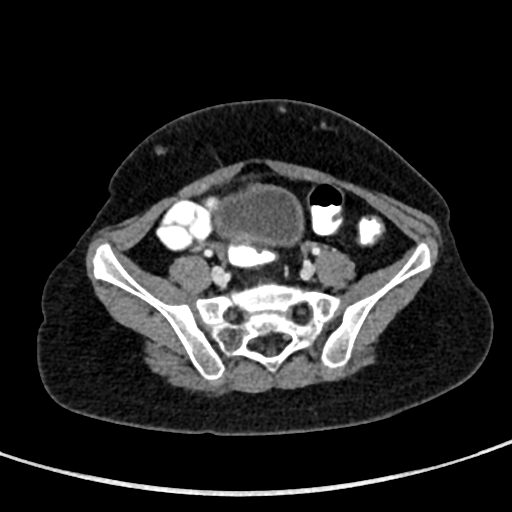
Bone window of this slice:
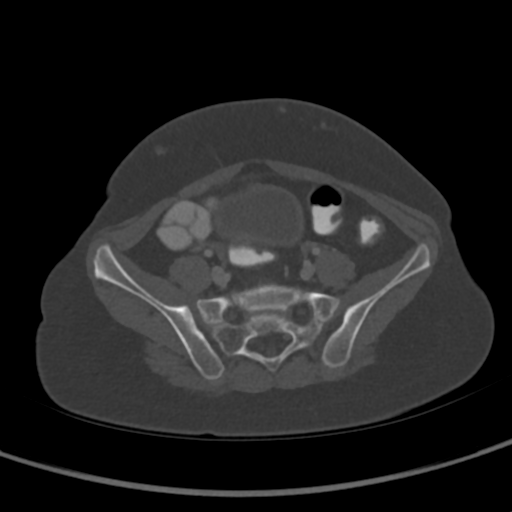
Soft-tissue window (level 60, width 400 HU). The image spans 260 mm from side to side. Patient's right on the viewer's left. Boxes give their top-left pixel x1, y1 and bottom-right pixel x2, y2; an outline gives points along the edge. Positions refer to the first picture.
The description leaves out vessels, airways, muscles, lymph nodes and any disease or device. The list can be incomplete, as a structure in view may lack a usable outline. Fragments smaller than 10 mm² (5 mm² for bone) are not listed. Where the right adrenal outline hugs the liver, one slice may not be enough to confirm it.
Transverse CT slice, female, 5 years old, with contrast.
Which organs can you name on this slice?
Small bowel, bladder, large bowel and gonad.
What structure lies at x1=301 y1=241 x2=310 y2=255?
Gonad.
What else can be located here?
Small bowel: outline [210, 195, 216, 196, 219, 199, 219, 203, 211, 216, 213, 224, 211, 233, 204, 239, 179, 250, 172, 250, 167, 247, 156, 234, 156, 228, 166, 211, 175, 202, 182, 199, 191, 200, 202, 206, 202, 200]
Bladder: outline [266, 186, 282, 188, 296, 198, 302, 214, 302, 229, 298, 238, 290, 244, 272, 245, 223, 235, 216, 227, 216, 213, 221, 203, 236, 193]
Large bowel: outline [231, 240, 265, 246, 276, 251, 278, 253, 277, 258, 268, 263, 254, 267, 244, 268, 232, 265, 229, 263, 227, 257, 227, 245]; outline [321, 182, 328, 182, 336, 186, 343, 192, 344, 196, 344, 209, 341, 226, 336, 233, 331, 235, 318, 234, 313, 230, 310, 209, 307, 202, 307, 196, 311, 188, 315, 184]; outline [366, 214, 379, 216, 383, 221, 385, 229, 385, 232, 381, 239, 374, 245, 368, 247, 359, 245, 355, 235, 356, 221, 361, 216]
Bone: outline [104, 244, 110, 247, 115, 258, 128, 275, 154, 298, 167, 305, 186, 305, 189, 308, 196, 327, 203, 334, 223, 366, 219, 377, 208, 379, 200, 372, 172, 325, 157, 308, 122, 287, 94, 275, 93, 260, 96, 250]; outline [264, 285, 292, 288, 302, 293, 319, 292, 339, 301, 311, 345, 293, 350, 273, 373, 266, 371, 260, 361, 245, 355, 226, 356, 212, 335, 213, 325, 204, 321, 196, 304, 198, 300, 225, 297, 232, 292, 239, 294] with a hole [303, 299, 314, 309, 314, 316, 306, 326, 301, 327, 288, 321, 285, 311, 290, 304] with a hole [238, 304, 252, 314, 249, 321, 245, 324, 224, 322, 221, 317, 223, 311, 229, 305] with a hole [270, 330, 283, 332, 292, 338, 278, 355, 266, 357, 246, 347, 250, 339]; outline [421, 244, 425, 244, 429, 250, 430, 265, 395, 284, 379, 297, 365, 316, 346, 361, 342, 365, 335, 367, 326, 365, 322, 359, 324, 347, 330, 336, 341, 325, 346, 309, 373, 295, 385, 286, 403, 268]
Body surface (skin): outline [254, 99, 309, 102, 354, 120, 392, 147, 439, 192, 447, 205, 461, 258, 491, 310, 492, 338, 481, 365, 455, 389, 401, 414, 368, 424, 309, 433, 246, 437, 166, 433, 99, 421, 62, 407, 45, 389, 36, 358, 42, 294, 49, 275, 97, 213, 118, 166, 142, 140, 189, 112, 216, 104]